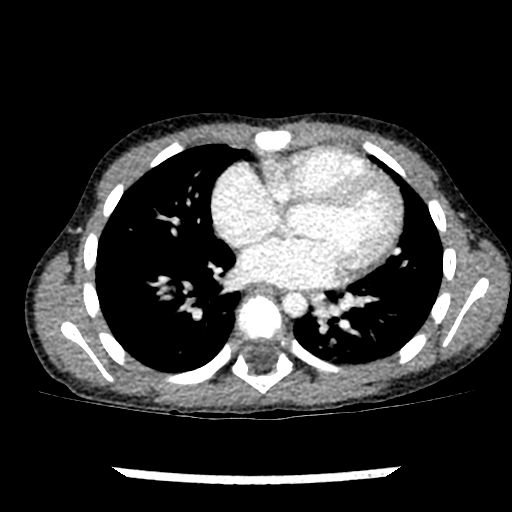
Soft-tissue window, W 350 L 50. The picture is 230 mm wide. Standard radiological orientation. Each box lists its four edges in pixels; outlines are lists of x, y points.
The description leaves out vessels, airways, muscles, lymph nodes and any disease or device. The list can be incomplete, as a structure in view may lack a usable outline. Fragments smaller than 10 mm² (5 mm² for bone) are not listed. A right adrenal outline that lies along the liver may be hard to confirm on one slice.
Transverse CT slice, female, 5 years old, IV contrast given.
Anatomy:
The right lung is at outline (220, 144) (243, 152) (216, 175) (209, 190) (211, 232) (231, 251) (233, 262) (225, 269) (211, 259) (205, 261) (215, 290) (204, 300) (192, 294) (198, 289) (196, 285) (181, 276) (174, 278) (169, 274) (156, 273) (154, 278) (144, 279) (147, 286) (155, 289) (154, 301) (137, 313) (142, 314) (156, 304) (180, 297) (181, 302) (168, 316) (173, 318) (187, 314) (192, 322) (203, 321) (199, 338) (201, 345) (208, 328) (209, 306) (215, 300) (228, 296) (232, 301) (219, 314) (224, 316) (230, 311) (231, 328) (217, 352) (204, 363) (190, 369) (159, 369) (147, 365) (118, 340) (102, 310) (96, 282) (98, 245) (118, 203) (141, 178) (169, 158) (187, 150) with a hole (200, 167) (202, 173) (193, 180) (194, 188) (201, 192) (200, 197) (188, 209) (183, 203) (183, 194) (191, 175) with a hole (150, 203) (162, 213) (176, 214) (185, 222) (178, 230) (178, 238) (169, 232) (166, 222) (151, 218) (154, 212); 39.8 cm². The heart is at outline (314, 145) (332, 145) (354, 151) (381, 169) (396, 185) (403, 201) (403, 220) (393, 249) (380, 265) (341, 287) (294, 290) (266, 280) (237, 283) (231, 271) (237, 264) (236, 255) (217, 234) (211, 214) (211, 198) (217, 179) (244, 157) (282, 154); 45.1 cm². Esophagus at left=242, top=282, right=276, bottom=294. Spinal canal: outline (259, 340) (271, 342) (277, 350) (277, 358) (274, 366) (271, 369) (263, 372) (253, 371) (248, 367) (246, 361) (247, 350) (252, 343). Left lung: outline (404, 186) (409, 187) (425, 205) (435, 227) (441, 246) (441, 276) (435, 298) (422, 323) (405, 342) (389, 345) (372, 327) (358, 322) (358, 319) (366, 319) (371, 306) (382, 300) (380, 295) (370, 292) (371, 283) (360, 282) (404, 251); 13.2 cm². Bones: outline (67, 321) (77, 328) (88, 347) (103, 368) (111, 376) (111, 381) (103, 376) (93, 362) (93, 360) (80, 345) (67, 338) (62, 333) (61, 326) (64, 322); left=83, top=234, right=97, bottom=269; left=83, top=284, right=98, bottom=316; left=100, top=333, right=124, bottom=363; left=103, top=185, right=122, bottom=216; left=151, top=143, right=181, bottom=166; outline (226, 345) (228, 345) (230, 348) (229, 358) (209, 377) (197, 383) (191, 384) (180, 384) (169, 381) (170, 377) (172, 376) (190, 372) (204, 366) (210, 362); outline (281, 354) (283, 354) (291, 362) (291, 369) (286, 375) (270, 386) (264, 393) (262, 393) (244, 379) (236, 375) (232, 369) (238, 357) (241, 356) (247, 366) (248, 375) (256, 377) (263, 375) (271, 375) (277, 371) (276, 364); outline (257, 296) (262, 296) (269, 300) (277, 308) (280, 316) (279, 327) (275, 329) (269, 337) (251, 337) (240, 326) (239, 318) (241, 309) (251, 298) (255, 298); outline (266, 131) (287, 132) (290, 136) (289, 141) (279, 149) (262, 149) (255, 140) (256, 135); outline (294, 340) (304, 350) (314, 357) (337, 368) (337, 371) (321, 369) (299, 357) (292, 350) (292, 342); outline (366, 142) (378, 147) (393, 158) (404, 171) (404, 175) (402, 175) (374, 154) (369, 152) (364, 147) (364, 144); left=400, top=335, right=425, bottom=363; left=429, top=200, right=446, bottom=231; left=432, top=293, right=450, bottom=323; left=443, top=249, right=456, bottom=279; outline (481, 278) (485, 278) (488, 281) (488, 287) (485, 293) (472, 302) (462, 316) (451, 339) (445, 346) (443, 344) (444, 340) (447, 337) (449, 331) (469, 297) (471, 291). Skin surface: outline (317, 112) (375, 118) (413, 134) (432, 151) (465, 199) (510, 249) (507, 299) (510, 304) (490, 345) (460, 370) (414, 393) (376, 403) (321, 411) (278, 411) (254, 415) (153, 413) (91, 403) (56, 381) (40, 362) (30, 341) (25, 320) (26, 291) (36, 265) (70, 218) (103, 156) (130, 132) (175, 116) (229, 113) (281, 117).